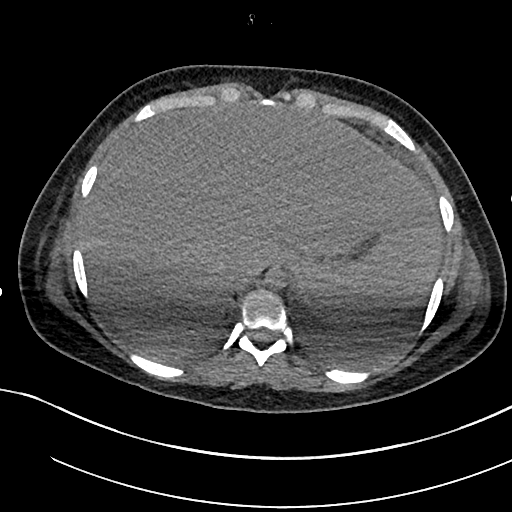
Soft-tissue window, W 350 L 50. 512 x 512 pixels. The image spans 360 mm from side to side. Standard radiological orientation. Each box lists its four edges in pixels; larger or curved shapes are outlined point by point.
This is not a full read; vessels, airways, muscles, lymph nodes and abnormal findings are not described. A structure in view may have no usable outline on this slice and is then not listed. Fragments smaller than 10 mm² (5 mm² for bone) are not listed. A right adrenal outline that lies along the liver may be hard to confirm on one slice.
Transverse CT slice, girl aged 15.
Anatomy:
[{"structure": "spinal canal", "location": ["left=248, top=327, right=277, bottom=343"]},
{"structure": "esophagus", "location": ["left=273, top=249, right=294, bottom=262"], "area": "1.2 cm²"},
{"structure": "liver", "location": ["outline (233, 105) (304, 110) (349, 126) (418, 179) (435, 201) (439, 215) (427, 214) (395, 223) (373, 232) (355, 246) (329, 251) (318, 257) (297, 256) (286, 247) (274, 249) (272, 261) (255, 272) (230, 297) (200, 357) (185, 365) (154, 361) (121, 345) (102, 321) (92, 301) (81, 245) (86, 203) (104, 157) (129, 129) (169, 112)"], "area": "274.8 cm²"},
{"structure": "spleen", "location": ["outline (429, 216) (439, 222) (441, 254) (432, 291) (415, 312) (382, 327) (342, 330) (320, 323) (305, 310) (292, 284) (289, 263) (297, 258) (325, 263) (354, 260) (371, 248) (383, 230)"], "area": "55.2 cm²"},
{"structure": "stomach", "location": ["left=323, top=248, right=361, bottom=262"], "area": "1.8 cm²"},
{"structure": "bones", "location": ["left=73, top=251, right=86, bottom=294", "left=82, top=167, right=96, bottom=195", "outline (133, 356) (138, 356) (151, 362) (161, 364) (163, 366) (175, 368) (180, 370) (181, 373) (169, 377) (159, 376) (150, 373) (135, 363) (132, 359)", "outline (198, 95) (211, 96) (215, 98) (215, 102) (211, 105) (182, 105) (179, 107) (161, 109) (150, 116) (141, 119) (136, 118) (145, 107) (153, 102) (170, 98) (190, 98) (192, 96)", "left=223, top=88, right=238, bottom=101", "left=224, top=323, right=242, bottom=348", "outline (244, 336) (256, 349) (260, 351) (268, 349) (278, 340) (284, 341) (285, 348) (280, 352) (270, 354) (265, 361) (261, 365) (259, 365) (254, 355) (240, 346) (240, 339)", "outline (259, 291) (271, 293) (281, 300) (285, 312) (284, 323) (285, 327) (290, 330) (292, 340) (291, 343) (286, 340) (287, 336) (280, 327) (269, 328) (266, 326) (258, 326) (250, 328) (244, 325) (242, 309) (247, 304) (246, 297) (251, 292)", "left=263, top=100, right=272, bottom=103", "left=283, top=93, right=289, bottom=99", "left=297, top=93, right=314, bottom=105", "outline (327, 104) (334, 104) (336, 106) (361, 106) (364, 109) (369, 110) (375, 114) (376, 113) (387, 120) (391, 120) (410, 139) (413, 144) (413, 149) (410, 149) (404, 145) (382, 127) (368, 119) (356, 114) (338, 115) (334, 113) (325, 112) (323, 109) (324, 106)", "left=327, top=370, right=366, bottom=383", "outline (439, 279) (442, 283) (442, 292) (439, 303) (428, 324) (424, 328) (422, 328) (424, 325) (426, 311) (428, 308) (433, 287) (437, 280)", "left=439, top=197, right=453, bottom=230"]},
{"structure": "skin surface", "location": ["outline (194, 64) (275, 66) (342, 74) (383, 88) (412, 106) (439, 133) (459, 161) (497, 241) (509, 293) (493, 340) (464, 367) (416, 391) (370, 405) (314, 413) (233, 411) (164, 397) (93, 369) (51, 347) (30, 324) (18, 283) (20, 241) (36, 199) (78, 137) (121, 92) (153, 74)"]}]